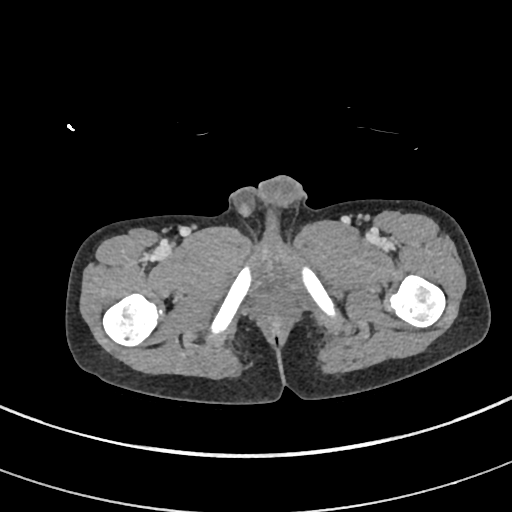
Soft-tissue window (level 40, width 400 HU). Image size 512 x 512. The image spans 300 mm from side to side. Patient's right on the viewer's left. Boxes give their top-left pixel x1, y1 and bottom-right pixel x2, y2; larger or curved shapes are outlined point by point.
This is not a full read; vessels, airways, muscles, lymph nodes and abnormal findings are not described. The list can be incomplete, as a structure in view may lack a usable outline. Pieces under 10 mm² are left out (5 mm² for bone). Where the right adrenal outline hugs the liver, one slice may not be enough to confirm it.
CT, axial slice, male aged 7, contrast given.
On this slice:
| Organ or tissue | Where |
|---|---|
| Right proximal femur | x1=103 y1=294 x2=158 y2=345; 7.2 cm² |
| Gonad (testis) | x1=232 y1=187 x2=254 y2=215; 1.7 cm² |
| Rectum | x1=270 y1=315 x2=281 y2=349; 1.2 cm² |
| Left proximal femur | x1=390 y1=275 x2=445 y2=327; 7.0 cm² |
| Other bones | outline [246, 267, 249, 270, 250, 276, 247, 291, 239, 303, 229, 323, 224, 329, 216, 333, 212, 330, 212, 324, 214, 319, 220, 310, 238, 274]; outline [304, 268, 309, 269, 315, 275, 326, 292, 333, 305, 334, 313, 332, 315, 324, 311, 309, 292, 303, 280, 302, 271] |
| Skin surface | outline [277, 176, 296, 181, 307, 198, 317, 206, 363, 199, 416, 200, 447, 213, 465, 235, 487, 293, 490, 317, 482, 340, 435, 367, 370, 391, 331, 399, 305, 399, 286, 394, 269, 403, 252, 405, 192, 403, 143, 395, 110, 385, 76, 362, 65, 332, 66, 294, 72, 263, 89, 236, 122, 220, 173, 214, 209, 216, 219, 212, 236, 191] |